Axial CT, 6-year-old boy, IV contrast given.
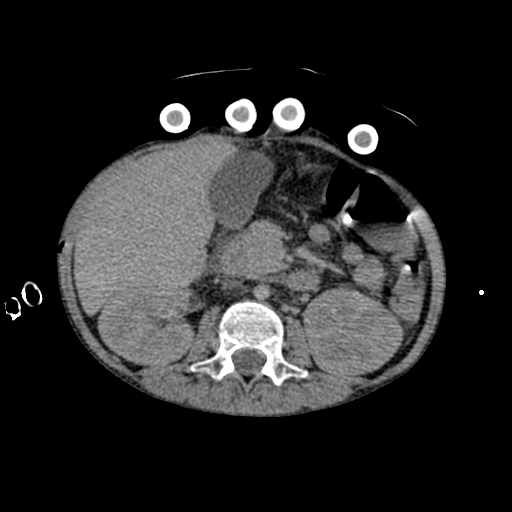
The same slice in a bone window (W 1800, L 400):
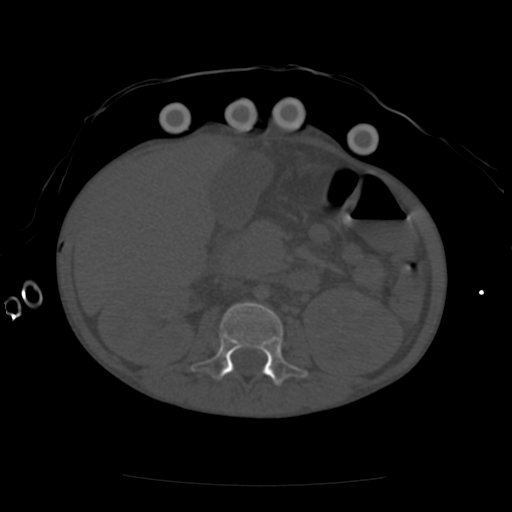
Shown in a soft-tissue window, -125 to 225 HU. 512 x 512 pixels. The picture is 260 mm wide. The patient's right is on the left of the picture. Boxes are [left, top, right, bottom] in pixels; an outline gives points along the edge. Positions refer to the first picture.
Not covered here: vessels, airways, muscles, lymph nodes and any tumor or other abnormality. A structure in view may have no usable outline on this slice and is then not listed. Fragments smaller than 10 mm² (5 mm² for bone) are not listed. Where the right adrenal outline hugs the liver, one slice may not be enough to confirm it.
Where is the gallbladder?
Outline 245,151 265,154 273,165 273,171 258,195 247,221 237,229 228,229 217,220 214,214 209,189 218,171 232,158.
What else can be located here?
Liver: outline 205,142 228,142 234,150 217,167 207,185 212,225 203,245 199,274 184,286 142,284 119,288 103,300 94,314 89,315 78,290 75,246 80,220 91,201 126,166 151,154
Right kidney: outline 141,287 185,289 197,298 198,307 182,316 193,332 192,343 187,351 168,363 136,363 112,350 100,336 98,321 107,300 118,291
Duodenum: [217, 237, 246, 276]; [284, 269, 319, 290]
Pancreas: [243, 220, 288, 275]
Left kidney: outline 340,288 355,290 378,301 394,316 401,328 401,341 395,351 383,364 366,373 346,375 324,371 310,350 303,322 304,310 318,295
Small intestine: [308, 222, 329, 244]; outline 349,242 352,242 358,246 365,255 375,256 381,262 384,276 381,286 379,288 367,289 360,287 356,283 354,278 354,266 346,261 342,256 343,249 345,245
Large intestine: outline 342,161 379,175 401,200 413,222 427,274 423,306 414,324 402,319 389,304 398,274 395,265 322,212 326,183 334,166
Bones: outline 245,302 260,304 276,315 282,330 281,357 289,365 305,371 306,376 285,377 276,384 262,372 267,356 259,348 248,345 239,347 231,354 233,371 220,378 206,371 190,369 195,362 205,362 217,354 221,344 220,325 224,315 232,306
Skin surface: outline 212,122 254,135 270,129 323,132 356,160 405,188 426,210 443,248 445,296 439,323 429,345 400,377 353,401 319,411 282,417 224,415 185,408 139,391 106,369 81,343 64,310 57,279 59,239 71,205 95,174 125,152 151,139 177,140